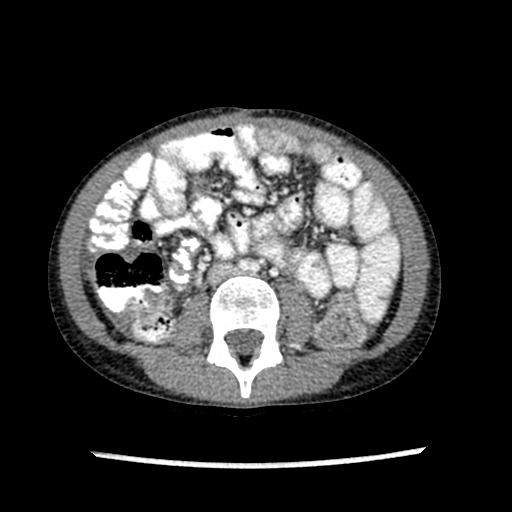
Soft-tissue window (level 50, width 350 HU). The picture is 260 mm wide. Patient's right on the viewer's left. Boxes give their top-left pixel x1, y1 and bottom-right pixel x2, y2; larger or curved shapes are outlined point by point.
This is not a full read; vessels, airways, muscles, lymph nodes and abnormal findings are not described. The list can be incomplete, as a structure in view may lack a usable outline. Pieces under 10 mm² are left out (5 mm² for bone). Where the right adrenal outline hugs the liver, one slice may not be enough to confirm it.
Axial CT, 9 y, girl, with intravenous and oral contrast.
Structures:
Small intestine: outline [234, 123, 255, 124, 328, 144, 351, 158, 374, 183, 391, 214, 401, 253, 397, 282, 377, 325, 366, 322, 356, 292, 351, 288, 334, 286, 318, 300, 296, 277, 280, 272, 264, 255, 248, 253, 214, 259, 214, 251, 209, 244, 203, 246, 197, 255, 187, 289, 183, 293, 174, 291, 170, 284, 170, 259, 177, 244, 192, 231, 178, 229, 158, 239, 154, 226, 138, 214, 143, 193, 131, 210, 127, 246, 86, 251, 90, 216, 110, 186, 133, 162, 169, 140] with a hole [290, 153, 301, 153, 320, 164, 313, 198, 316, 220, 332, 229, 350, 225, 358, 241, 364, 245, 361, 248, 331, 241, 326, 244, 324, 256, 319, 250, 300, 248, 293, 242, 292, 236, 304, 220, 303, 189, 252, 217, 242, 216, 233, 208, 227, 210, 219, 199, 209, 194, 186, 194, 189, 176, 207, 170, 216, 162, 233, 175, 231, 193, 235, 199, 261, 206, 267, 189, 255, 175, 252, 158, 258, 158, 264, 174, 279, 175, 291, 169]. The large intestine is at outline [139, 219, 149, 223, 153, 229, 153, 248, 163, 258, 169, 293, 178, 315, 177, 335, 163, 345, 133, 337, 126, 320, 111, 313, 101, 301, 92, 274, 93, 261, 98, 255, 135, 249, 129, 229, 131, 223]; outline [350, 290, 354, 293, 357, 311, 367, 328, 366, 341, 358, 347, 347, 349, 324, 349, 313, 345, 311, 342, 312, 330, 325, 315, 330, 299, 339, 292]. Skeleton at outline [238, 276, 253, 277, 265, 282, 273, 291, 279, 313, 274, 339, 281, 360, 273, 366, 263, 368, 253, 377, 247, 397, 242, 396, 240, 383, 231, 370, 208, 361, 214, 340, 210, 318, 212, 299, 224, 282] with a hole [237, 327, 252, 327, 264, 334, 259, 357, 252, 367, 245, 371, 237, 366, 223, 340, 223, 335, 228, 330]. The outer skin contour is at outline [212, 107, 287, 109, 330, 122, 383, 155, 417, 195, 437, 243, 441, 271, 439, 308, 425, 347, 416, 360, 389, 383, 363, 395, 330, 403, 251, 409, 186, 405, 139, 394, 106, 379, 84, 363, 62, 337, 49, 300, 48, 256, 56, 223, 71, 193, 93, 166, 130, 138, 176, 116].